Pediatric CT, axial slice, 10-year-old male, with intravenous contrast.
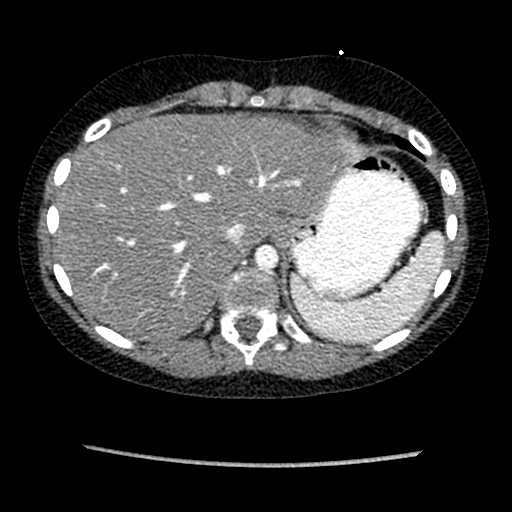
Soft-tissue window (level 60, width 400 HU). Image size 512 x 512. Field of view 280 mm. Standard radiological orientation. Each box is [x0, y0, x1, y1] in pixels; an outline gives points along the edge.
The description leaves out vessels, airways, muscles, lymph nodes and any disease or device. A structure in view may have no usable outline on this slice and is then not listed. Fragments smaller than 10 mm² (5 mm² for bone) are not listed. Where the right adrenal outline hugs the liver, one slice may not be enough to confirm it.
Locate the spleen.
Outline 432,230 439,231 444,237 439,271 423,303 396,329 372,341 342,343 318,334 303,319 292,298 291,273 299,276 316,296 325,300 359,300 378,290 402,269 424,236.
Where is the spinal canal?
At [235, 317, 259, 335].
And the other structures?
Left lung: [396, 138, 413, 150]
Heart: outline 321,121 340,124 353,130 359,136 355,139 352,139 336,135 325,129 321,125
Liver: outline 180,114 268,118 358,145 365,151 337,170 313,212 282,218 275,228 246,246 228,270 215,301 195,327 174,338 144,339 105,325 77,297 57,253 59,203 75,162 99,139 139,120
Stomach: outline 366,154 385,156 402,169 418,193 422,207 421,224 392,268 377,284 353,297 329,297 317,292 302,277 285,247 284,230 294,220 314,214 325,202 338,172 350,161
Bones: [46, 206, 58, 232]; [53, 264, 71, 295]; [54, 159, 70, 185]; [85, 119, 109, 141]; outline 97,326 101,326 114,331 123,338 128,340 131,343 131,345 129,347 120,347 112,343 96,331; [205, 324, 209, 332]; outline 263,309 266,309 269,314 275,314 276,332 273,335 269,336 258,348 251,358 252,363 247,364 245,362 246,359 244,354 234,344 230,343 222,335 221,320 231,310 236,310 237,313 231,320 234,322 233,326 238,334 237,341 244,345 252,346 260,341 257,337 257,334 263,325 263,319 258,315 258,312; [238, 302, 257, 312]; [241, 279, 260, 296]; outline 285,314 288,314 297,326 307,336 309,340 308,342 294,341 287,335 284,326 281,323 281,316; outline 404,329 409,331 408,334 401,341 379,351 374,348 374,346 384,338; outline 412,129 419,132 429,143 431,149 431,153 429,155 417,149 410,141 409,131; [434, 270, 450, 296]; [440, 170, 456, 194]; [446, 214, 457, 239]
Skin surface: outline 173,54 211,54 252,60 308,55 348,56 395,72 429,98 461,139 477,168 489,223 487,254 477,293 465,317 449,337 422,361 385,381 350,391 287,399 222,399 169,393 104,373 60,344 36,311 20,265 18,214 31,164 55,124 97,83 136,62